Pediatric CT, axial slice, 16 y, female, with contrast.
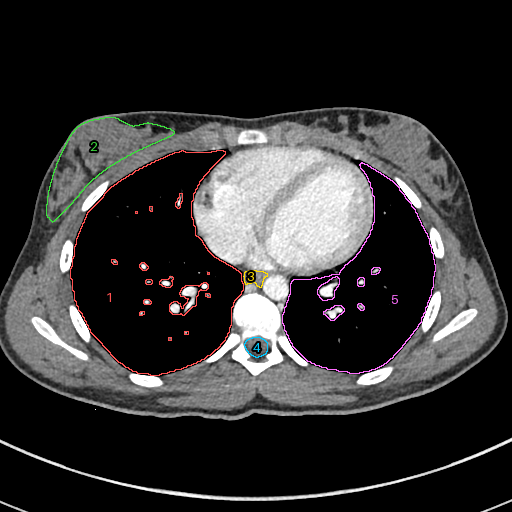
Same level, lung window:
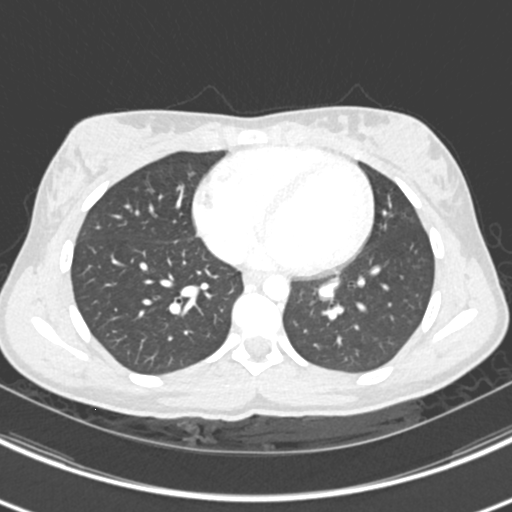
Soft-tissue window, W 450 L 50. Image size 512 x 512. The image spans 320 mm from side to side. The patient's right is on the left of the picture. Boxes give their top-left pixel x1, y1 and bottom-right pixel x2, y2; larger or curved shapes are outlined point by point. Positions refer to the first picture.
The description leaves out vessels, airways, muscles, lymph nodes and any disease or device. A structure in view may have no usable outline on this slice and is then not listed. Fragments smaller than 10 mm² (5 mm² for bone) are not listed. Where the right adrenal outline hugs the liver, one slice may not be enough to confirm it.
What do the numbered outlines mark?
1: right lung
2: right breast
3: esophagus
4: spinal canal
5: left lung
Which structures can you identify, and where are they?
- Spinal canal: x1=244 y1=337 x2=267 y2=357
- Right lung: outline [181, 150, 225, 151, 199, 182, 191, 202, 191, 216, 195, 234, 207, 249, 241, 273, 243, 290, 231, 308, 231, 325, 225, 340, 210, 355, 159, 375, 137, 373, 110, 354, 90, 332, 78, 310, 70, 278, 74, 246, 87, 212, 111, 186, 135, 170] with a hole [170, 276, 173, 278, 169, 287, 159, 283] with a hole [204, 282, 208, 287, 198, 291, 196, 304, 183, 315, 169, 310, 174, 301, 182, 308, 187, 302, 188, 299, 179, 293, 183, 287, 199, 286]
- Left lung: outline [361, 162, 392, 180, 411, 203, 429, 238, 435, 271, 421, 322, 402, 347, 375, 369, 349, 373, 307, 361, 292, 346, 284, 330, 282, 314, 293, 279, 338, 274, 369, 235, 374, 221, 374, 197, 360, 168] with a hole [336, 276, 339, 283, 334, 296, 323, 300, 317, 293, 318, 288] with a hole [335, 305, 344, 310, 331, 320, 323, 312]
- Heart: outline [282, 144, 312, 146, 352, 162, 363, 173, 371, 193, 372, 221, 360, 246, 345, 261, 310, 275, 243, 268, 229, 263, 210, 250, 194, 221, 194, 198, 216, 166, 238, 150]
- Esophagus: x1=243 y1=270 x2=267 y2=287
- Right breast: outline [104, 117, 115, 117, 133, 126, 147, 122, 157, 124, 170, 128, 174, 133, 108, 167, 52, 222, 46, 215, 46, 204, 59, 156, 77, 126]
- Left breast: outline [347, 112, 400, 116, 423, 127, 461, 186, 462, 204, 459, 212, 451, 218, 443, 217, 403, 171, 343, 142, 336, 132, 336, 119]
- Skeleton: outline [34, 317, 38, 317, 47, 323, 64, 343, 83, 352, 87, 356, 87, 359, 81, 359, 77, 357, 64, 347, 52, 342, 43, 336, 32, 323, 31, 320]; x1=59 y1=240 x2=72 y2=271; outline [70, 306, 73, 306, 77, 310, 89, 332, 89, 339, 87, 341, 82, 338, 72, 323, 69, 313]; outline [104, 182, 107, 182, 107, 185, 102, 194, 87, 209, 83, 210, 82, 205, 86, 198]; x1=130 y1=374 x2=161 y2=387; outline [231, 334, 237, 334, 240, 340, 219, 358, 214, 361, 208, 362, 207, 360, 224, 345]; outline [248, 293, 259, 294, 277, 307, 280, 324, 275, 334, 278, 337, 285, 336, 290, 346, 306, 362, 306, 365, 300, 365, 296, 362, 277, 340, 275, 345, 282, 356, 282, 360, 272, 364, 257, 375, 253, 375, 232, 357, 233, 351, 240, 344, 243, 344, 249, 355, 247, 359, 256, 363, 266, 361, 266, 356, 272, 351, 272, 341, 259, 334, 242, 339, 244, 328, 236, 323, 234, 308, 238, 300]; x1=238 y1=131 x2=266 y2=143; outline [387, 367, 390, 367, 392, 369, 385, 379, 371, 384, 359, 384, 357, 382, 359, 378, 364, 374]; outline [396, 178, 401, 180, 417, 196, 421, 203, 419, 207, 416, 207, 408, 198, 396, 181]; outline [436, 292, 439, 292, 440, 294, 440, 305, 435, 319, 431, 325, 424, 331, 422, 328, 422, 321, 430, 300]; x1=430 y1=228 x2=444 y2=257; outline [470, 309, 475, 309, 477, 312, 470, 321, 459, 329, 449, 333, 442, 338, 436, 341, 433, 340, 434, 336, 456, 316, 463, 311]
- Outer skin contour: outline [343, 106, 384, 110, 416, 120, 444, 147, 463, 178, 510, 315, 497, 344, 464, 373, 423, 395, 353, 414, 257, 414, 239, 419, 159, 417, 116, 411, 56, 393, 29, 378, 1, 353, 1, 285, 28, 235, 42, 180, 65, 140, 79, 124, 96, 116, 146, 110, 256, 118]